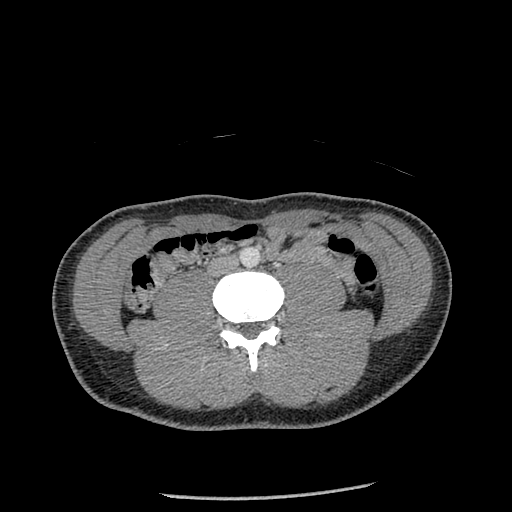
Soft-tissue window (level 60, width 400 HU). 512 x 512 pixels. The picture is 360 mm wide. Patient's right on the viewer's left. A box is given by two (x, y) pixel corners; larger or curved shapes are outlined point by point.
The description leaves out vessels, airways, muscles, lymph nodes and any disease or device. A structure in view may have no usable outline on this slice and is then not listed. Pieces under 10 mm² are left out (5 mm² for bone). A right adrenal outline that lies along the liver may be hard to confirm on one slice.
Axial CT image, boy aged 15.
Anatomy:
- Small intestine: outline (244, 223) (320, 230) (323, 233) (323, 248) (329, 254) (348, 262) (355, 284) (348, 285) (328, 267) (316, 261) (264, 260) (263, 246) (259, 242) (242, 246) (222, 245) (206, 263) (185, 265) (169, 276) (150, 251) (152, 244) (162, 238) (231, 228)
- Large intestine: (123, 253)-(165, 313); outline (331, 231) (337, 232) (358, 244) (374, 260) (379, 270) (379, 283) (374, 292) (365, 294) (360, 289) (355, 279) (351, 263) (344, 257) (331, 253) (326, 249) (326, 236)
- Bones: outline (246, 271) (262, 272) (271, 276) (283, 290) (281, 305) (268, 319) (233, 322) (221, 315) (214, 306) (212, 296) (219, 281) (227, 275); outline (273, 326) (278, 330) (275, 337) (275, 343) (271, 345) (267, 342) (264, 342) (259, 347) (257, 353) (257, 366) (254, 369) (250, 367) (247, 350) (242, 346) (230, 347) (221, 335) (223, 331) (229, 330) (242, 335) (248, 340) (252, 340) (256, 338) (261, 332)
- Skin surface: outline (294, 192) (365, 198) (396, 206) (418, 217) (440, 241) (451, 272) (449, 311) (433, 352) (409, 381) (369, 409) (330, 425) (305, 429) (215, 431) (178, 429) (154, 423) (112, 409) (82, 387) (60, 342) (52, 311) (52, 290) (58, 266) (80, 234) (106, 214) (133, 204) (196, 194) (256, 199)